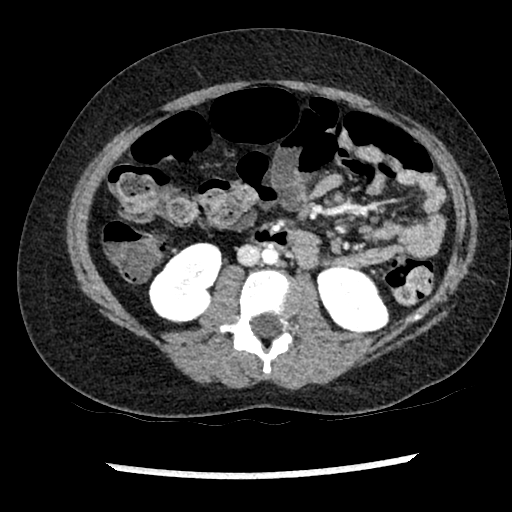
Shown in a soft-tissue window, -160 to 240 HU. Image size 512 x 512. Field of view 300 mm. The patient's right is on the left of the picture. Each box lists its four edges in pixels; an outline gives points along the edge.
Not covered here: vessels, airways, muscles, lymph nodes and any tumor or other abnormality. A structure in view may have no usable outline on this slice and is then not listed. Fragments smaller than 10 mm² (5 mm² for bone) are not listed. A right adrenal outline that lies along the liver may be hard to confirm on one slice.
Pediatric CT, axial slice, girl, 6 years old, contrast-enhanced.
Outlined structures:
| Structure | Location |
|---|---|
| Large intestine | outline (251, 149) (268, 156) (269, 181) (277, 193) (277, 204) (266, 208) (254, 223) (240, 231) (210, 229) (200, 222) (180, 227) (165, 219) (141, 223) (141, 229) (163, 232) (171, 249) (146, 282) (132, 284) (126, 281) (105, 256) (100, 240) (102, 224) (115, 216) (119, 205) (106, 186) (105, 176) (110, 167) (114, 164) (151, 166) (168, 172) (177, 185) (191, 187) (204, 177) (235, 178) (235, 158); outline (264, 85) (289, 90) (300, 103) (296, 124) (277, 142) (257, 146) (227, 142) (206, 120) (214, 145) (195, 159) (143, 163) (128, 152) (137, 136) (178, 111) (194, 109) (205, 117) (211, 101) (220, 94); outline (402, 255) (408, 255) (417, 259) (431, 258) (434, 261) (434, 280) (431, 292) (425, 300) (413, 305) (404, 305) (396, 300) (381, 279) (382, 274) (394, 260) |
| Right kidney | outline (198, 243) (211, 244) (220, 253) (216, 277) (206, 288) (210, 295) (210, 302) (192, 319) (186, 321) (166, 319) (152, 304) (150, 297) (152, 282) (175, 255) |
| Duodenum | outline (263, 226) (269, 228) (272, 231) (284, 229) (287, 230) (288, 246) (285, 249) (280, 250) (272, 243) (267, 243) (264, 246) (259, 246) (244, 239) (244, 236) (248, 232) |
| Small intestine | outline (315, 95) (331, 98) (348, 110) (372, 112) (394, 122) (430, 153) (448, 197) (441, 208) (446, 217) (446, 230) (438, 254) (419, 257) (402, 252) (362, 268) (342, 264) (307, 267) (297, 262) (290, 242) (290, 233) (294, 229) (315, 233) (330, 254) (339, 255) (363, 250) (371, 244) (359, 232) (365, 224) (395, 220) (412, 224) (424, 215) (418, 187) (390, 180) (379, 195) (369, 196) (365, 191) (365, 181) (353, 175) (296, 211) (289, 212) (280, 207) (280, 195) (271, 178) (272, 160) (278, 146) (296, 127) (307, 101) |
| Left kidney | outline (336, 266) (357, 270) (369, 279) (389, 309) (388, 319) (383, 326) (370, 331) (353, 331) (342, 327) (332, 318) (318, 290) (318, 276) (323, 270) |
| Skeleton | outline (260, 271) (275, 271) (285, 279) (288, 286) (280, 306) (282, 309) (278, 313) (273, 310) (263, 311) (253, 315) (248, 322) (253, 335) (261, 344) (262, 351) (265, 354) (269, 352) (273, 342) (284, 333) (291, 337) (288, 348) (270, 360) (268, 373) (263, 370) (264, 361) (257, 354) (244, 349) (238, 350) (234, 347) (234, 333) (232, 331) (220, 330) (221, 326) (231, 326) (238, 322) (241, 314) (240, 297) (244, 284) (251, 274) |
| Outer skin contour | outline (243, 28) (290, 28) (332, 34) (363, 42) (399, 58) (430, 80) (456, 107) (482, 142) (497, 173) (510, 213) (511, 239) (510, 288) (497, 319) (476, 352) (457, 371) (376, 413) (319, 415) (272, 408) (185, 418) (123, 413) (87, 398) (58, 377) (36, 351) (24, 325) (16, 280) (24, 220) (42, 175) (81, 110) (105, 84) (136, 61) (191, 38) |